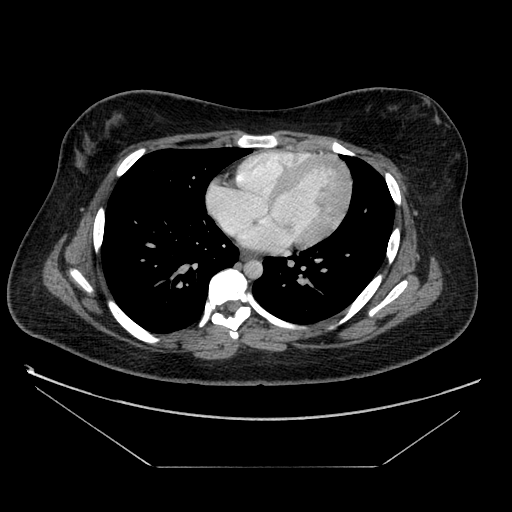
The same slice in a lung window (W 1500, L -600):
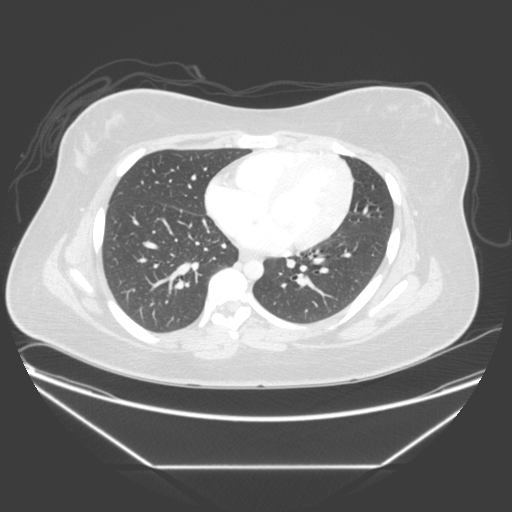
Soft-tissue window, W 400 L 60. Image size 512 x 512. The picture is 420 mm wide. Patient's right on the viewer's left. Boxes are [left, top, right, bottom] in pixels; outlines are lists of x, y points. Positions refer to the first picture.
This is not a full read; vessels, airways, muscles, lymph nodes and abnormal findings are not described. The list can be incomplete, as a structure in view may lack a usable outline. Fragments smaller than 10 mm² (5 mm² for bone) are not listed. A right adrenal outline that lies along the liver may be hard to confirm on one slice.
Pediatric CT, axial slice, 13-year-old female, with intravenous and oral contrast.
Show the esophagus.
Outline 243,250 258,256 261,259 258,260 255,258 251,258 244,261 240,258 240,252.
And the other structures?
- Spinal canal: [226, 300, 240, 312]
- Right lung: outline 170,148 247,148 249,152 215,174 203,197 205,212 237,249 237,260 210,277 203,309 192,323 157,333 137,323 116,302 104,275 102,242 108,201 120,178 143,156 with a hole 146,241 151,241 156,247 147,248 144,245 with a hole 194,261 198,268 177,276 171,288 168,280 153,286 182,263 with a hole 179,280 188,285 176,288 175,284
- Left lung: outline 347,156 368,164 385,181 393,201 393,223 385,255 367,284 341,310 311,323 287,321 264,308 254,296 252,286 264,272 263,262 267,258 284,258 287,266 292,268 295,262 291,258 294,255 298,256 328,238 340,225 348,212 354,183 344,159 with a hole 315,257 324,259 319,264 315,264 313,262 with a hole 299,273 306,275 317,289 299,285 295,281
- Heart: outline 269,148 335,154 345,162 351,177 347,207 336,228 318,242 282,255 264,255 238,245 210,215 205,203 208,186 214,177 248,155
- Right breast: outline 138,90 212,104 219,112 219,123 209,130 140,141 124,150 104,174 94,179 78,180 68,176 60,167 60,152 74,123 95,104 116,94
- Left breast: outline 376,88 417,92 436,103 448,116 466,158 463,184 452,201 437,205 417,204 408,194 398,165 387,155 337,137 299,130 289,122 292,111 297,107
- Skeleton: outline 74,270 78,271 91,287 90,291 86,290 72,276 71,272; [93, 209, 103, 250]; outline 111,302 115,304 134,323 157,340 154,342 147,342 136,337 128,331 112,313 109,305; outline 140,149 144,151 143,153 123,173 119,175 117,171 120,164 130,154; outline 229,269 237,270 243,275 246,281 246,287 243,292 246,295 249,294 253,300 266,312 291,326 285,327 272,323 266,317 260,314 249,301 242,301 240,299 228,299 222,303 216,304 209,312 206,321 201,326 200,323 205,314 206,304 210,301 210,281 217,274; outline 242,306 248,307 250,309 250,313 235,330 237,333 236,338 233,338 229,334 230,329 228,327 220,324 215,324 211,319 215,313 221,314 226,319 229,317 233,318 236,314 236,311; [238, 135, 276, 147]; [332, 142, 353, 155]; outline 378,276 380,276 381,278 379,285 370,298 353,315 345,321 340,322 347,315 352,304 358,296; outline 404,280 407,282 407,285 404,289 394,299 380,308 373,315 370,315 369,312 382,302 388,294; outline 386,174 389,174 395,180 398,186 400,192 399,203 397,203 394,200 390,193 388,184 386,182; [387, 229, 399, 261]
- Outer skin contour: outline 372,87 403,88 428,96 448,115 465,147 467,176 462,209 477,270 477,302 468,325 449,344 419,361 364,379 292,387 207,387 151,381 106,369 26,333 12,318 6,299 12,263 54,181 60,147 67,130 94,103 129,90 158,90 233,108 277,110